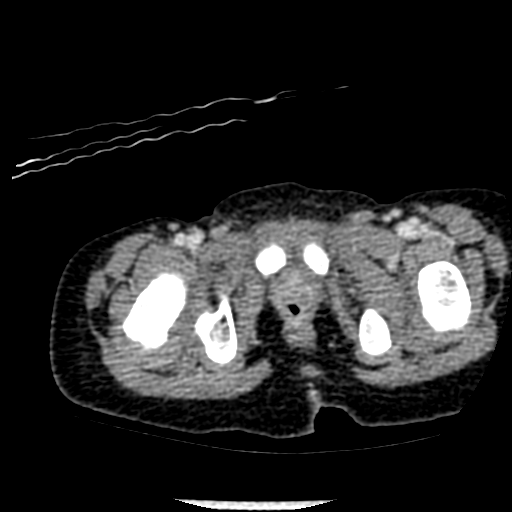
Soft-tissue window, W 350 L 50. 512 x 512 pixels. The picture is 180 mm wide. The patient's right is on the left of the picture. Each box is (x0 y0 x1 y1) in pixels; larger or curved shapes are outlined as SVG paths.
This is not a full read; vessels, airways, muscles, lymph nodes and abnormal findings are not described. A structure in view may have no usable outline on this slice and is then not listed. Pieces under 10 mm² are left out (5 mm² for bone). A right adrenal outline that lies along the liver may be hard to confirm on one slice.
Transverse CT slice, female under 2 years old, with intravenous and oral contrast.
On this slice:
- Upper right femur: outline M167 275L173 276L182 282L184 301L167 328L165 339L156 347H145L139 340L131 338L126 333L124 322L145 289L156 279Z
- Rectum: (284 299 304 320)
- Upper left femur: outline M439 261L451 264L459 272L469 297V309L465 321L449 330L435 329L428 323L422 312L420 271L423 267Z
- Remaining bones: outline M223 300L227 302L230 308L236 336V349L235 354L231 359L220 364L212 360L206 353L205 345L196 331L195 324L198 318L205 312L209 314L215 313L219 309Z; (256 245 285 274); (304 244 328 273); outline M370 309L373 310L385 323L389 332V339L391 343L386 351L376 355L370 354L362 349L359 337L362 316Z
- Body surface (skin): outline M274 183L344 189L383 199L430 189L470 187L487 190L510 206L507 212L511 239L507 300L510 308L487 362L465 400L455 410L437 419L399 426H372L344 415L329 414L300 435L278 439L241 433L176 432L97 413L69 399L57 384L51 368L49 328L58 282L73 255L91 240L128 224L154 217L198 215L240 191Z